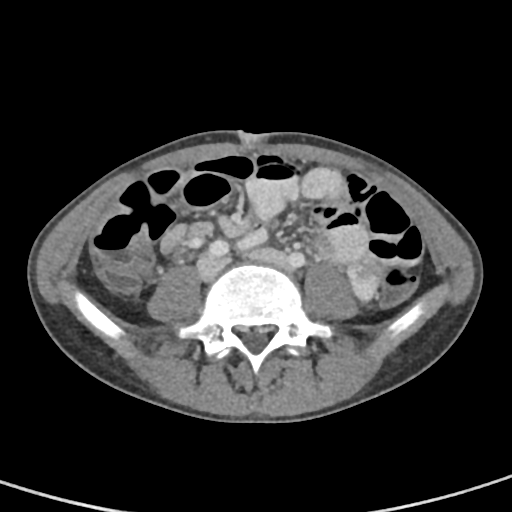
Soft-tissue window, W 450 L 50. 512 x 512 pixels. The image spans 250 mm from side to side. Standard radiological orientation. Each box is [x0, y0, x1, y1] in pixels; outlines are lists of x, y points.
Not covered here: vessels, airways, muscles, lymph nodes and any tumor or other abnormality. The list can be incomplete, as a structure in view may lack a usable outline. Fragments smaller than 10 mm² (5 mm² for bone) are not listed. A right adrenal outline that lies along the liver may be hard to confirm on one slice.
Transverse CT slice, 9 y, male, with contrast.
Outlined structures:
[{"structure": "small bowel", "location": ["outline 227,154 277,154 302,168 330,165 365,176 393,196 412,217 423,239 422,258 408,267 400,264 386,266 371,302 363,306 357,300 345,270 325,260 314,244 315,226 311,216 314,202 311,198 300,197 278,214 270,226 268,241 244,253 238,253 235,248 236,240 251,225 246,188 241,180 232,181 232,191 225,200 204,210 187,207 178,195 154,201 144,177 147,172"]},
{"structure": "large bowel", "location": ["outline 135,180 143,180 152,201 155,204 165,202 177,214 177,219 154,244 154,269 140,295 125,297 109,290 96,275 89,240 103,210", "[380, 266, 418, 308]"]},
{"structure": "bone", "location": ["outline 78,293 86,298 121,330 116,337 106,334 86,318 78,307 78,303 76,300 76,295", "outline 241,266 267,267 286,276 299,294 300,307 307,319 327,326 330,335 310,334 303,346 283,344 274,348 263,358 257,371 247,355 235,346 230,346 226,354 218,357 218,352 209,354 205,350 200,338 182,337 180,330 194,325 202,316 212,286 223,275 with a hole 263,323 274,323 279,330 257,355 251,354 230,330 236,324", "[390, 304, 421, 332]"]},
{"structure": "body surface (skin)", "location": ["outline 217,130 301,132 336,140 387,162 440,202 467,230 482,264 481,289 473,312 447,351 414,378 377,397 329,415 282,423 235,423 185,415 115,389 73,362 46,331 30,295 28,259 39,233 67,203 115,168 179,138"]}]